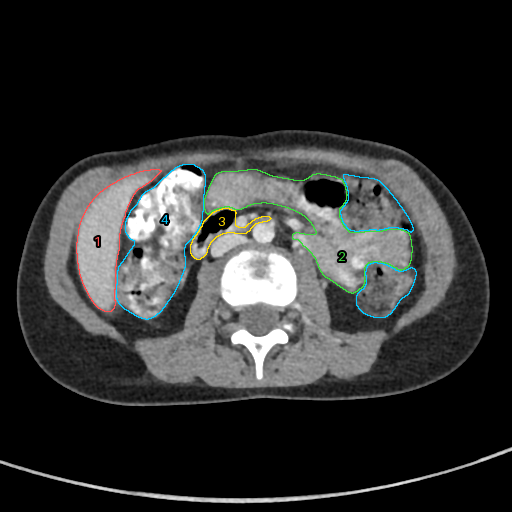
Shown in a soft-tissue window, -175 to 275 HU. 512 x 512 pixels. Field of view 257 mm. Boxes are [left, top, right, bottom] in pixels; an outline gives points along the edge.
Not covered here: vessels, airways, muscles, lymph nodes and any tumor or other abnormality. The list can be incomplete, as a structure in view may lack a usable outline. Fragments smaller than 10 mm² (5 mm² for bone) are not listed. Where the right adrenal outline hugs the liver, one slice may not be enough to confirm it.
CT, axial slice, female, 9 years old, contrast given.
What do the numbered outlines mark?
1: liver
2: small intestine
3: duodenum
4: large intestine
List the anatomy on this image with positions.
Liver: outline 150,169 161,171 135,192 127,207 119,234 115,305 111,311 104,311 93,303 79,274 76,253 79,224 87,206 100,191 125,176
Large intestine: outline 182,164 194,164 205,174 202,220 185,245 185,267 174,293 159,313 148,319 141,318 124,309 116,298 118,266 134,244 125,232 125,221 141,195; outline 343,174 379,180 402,207 412,224 413,230 410,232 397,227 359,231 348,229 340,214 340,210 348,199; [356, 262, 416, 317]
Duodenum: outline 222,208 235,210 235,224 239,227 244,227 255,218 261,216 269,216 271,218 267,221 256,223 246,233 227,232 217,236 210,243 207,252 203,257 200,259 194,258 190,253 190,244 192,239 199,230 203,221 212,212
Small intestine: outline 247,169 294,180 303,180 316,173 342,179 347,194 339,209 343,225 350,232 386,229 408,232 412,246 409,265 400,270 384,262 369,262 364,268 363,286 351,293 325,277 312,254 292,238 295,232 316,232 300,213 262,202 241,209 225,206 207,214 204,198 214,175 221,171
Skeleton: outline 243,251 275,253 290,263 296,277 296,294 292,301 283,306 262,301 232,305 224,299 221,285 224,268 234,256; outline 240,329 244,329 253,336 257,337 264,336 274,329 280,329 284,331 288,337 285,343 276,343 268,350 263,359 262,376 260,379 258,379 256,376 255,361 251,352 243,344 235,344 231,340 231,336
Outer skin contour: outline 286,129 328,131 394,146 421,161 450,190 477,237 489,281 485,328 468,358 448,375 423,387 363,399 257,398 184,405 120,405 80,395 51,378 36,362 24,340 18,318 16,287 20,258 32,218 58,177 76,162 101,152 182,136 244,135